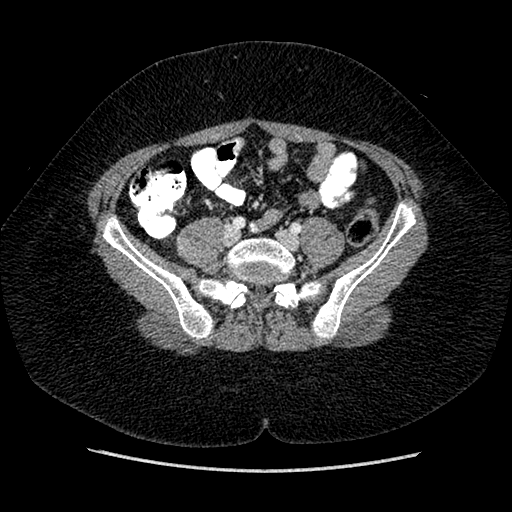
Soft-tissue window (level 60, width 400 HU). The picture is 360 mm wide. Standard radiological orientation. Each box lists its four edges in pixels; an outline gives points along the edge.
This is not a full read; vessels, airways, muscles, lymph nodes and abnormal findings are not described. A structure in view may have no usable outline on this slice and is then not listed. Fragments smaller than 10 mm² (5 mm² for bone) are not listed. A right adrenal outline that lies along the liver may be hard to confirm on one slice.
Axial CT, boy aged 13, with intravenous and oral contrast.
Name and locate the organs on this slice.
| Structure | Location |
|---|---|
| Small intestine | outline (235, 136) (243, 138) (244, 144) (237, 155) (235, 164) (222, 178) (222, 181) (225, 184) (245, 192) (244, 200) (240, 205) (235, 205) (223, 199) (206, 187) (195, 175) (190, 162) (192, 154) (200, 148) (214, 147); outline (269, 208) (277, 208) (281, 210) (283, 212) (281, 218) (273, 226) (264, 231) (258, 233) (250, 231) (248, 228) (249, 222) (258, 220); left=266, top=137, right=287, bottom=172; outline (321, 142) (332, 143) (336, 148) (335, 155) (343, 151) (351, 151) (358, 159) (363, 159) (367, 165) (365, 173) (357, 172) (356, 179) (349, 188) (355, 191) (355, 196) (347, 203) (332, 209) (326, 208) (322, 204) (316, 208) (307, 208) (302, 206) (297, 198) (299, 193) (309, 188) (316, 191) (318, 189) (318, 184) (308, 179) (306, 171) (318, 152) (316, 145) |
| Large intestine | outline (167, 155) (173, 156) (182, 165) (186, 177) (186, 188) (172, 205) (176, 217) (174, 229) (164, 237) (158, 238) (149, 235) (140, 224) (137, 218) (140, 208) (130, 198) (129, 183) (142, 166) (152, 165) (158, 158); left=346, top=196, right=379, bottom=246 |
| Skeleton | outline (113, 217) (117, 220) (129, 242) (149, 261) (180, 278) (192, 299) (209, 315) (211, 327) (206, 336) (196, 337) (188, 333) (182, 327) (174, 301) (164, 286) (104, 238) (105, 227) (108, 220); left=199, top=280, right=247, bottom=308; left=228, top=239, right=294, bottom=272; left=274, top=283, right=319, bottom=307; outline (400, 204) (411, 208) (415, 222) (387, 251) (380, 262) (350, 292) (343, 305) (340, 321) (335, 332) (325, 337) (318, 335) (314, 330) (313, 323) (320, 309) (328, 301) (336, 281) (343, 275) (363, 265) (379, 250) (387, 237) |
| Outer skin contour | outline (248, 40) (320, 46) (368, 67) (397, 88) (463, 155) (500, 196) (509, 213) (510, 294) (487, 363) (479, 377) (461, 394) (415, 423) (376, 437) (341, 443) (287, 443) (262, 435) (248, 443) (224, 449) (161, 447) (127, 437) (59, 402) (33, 380) (20, 354) (1, 294) (1, 225) (92, 111) (132, 76) (164, 58) |